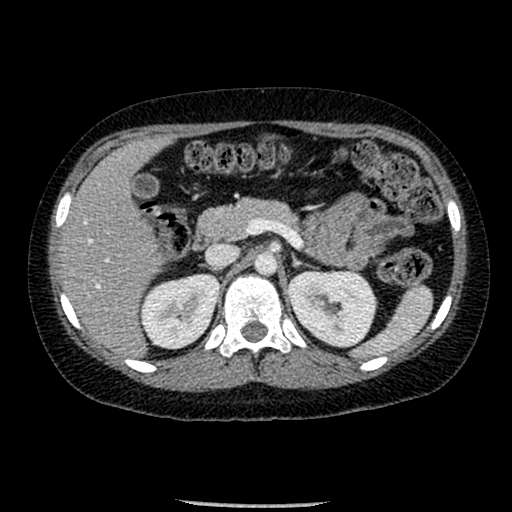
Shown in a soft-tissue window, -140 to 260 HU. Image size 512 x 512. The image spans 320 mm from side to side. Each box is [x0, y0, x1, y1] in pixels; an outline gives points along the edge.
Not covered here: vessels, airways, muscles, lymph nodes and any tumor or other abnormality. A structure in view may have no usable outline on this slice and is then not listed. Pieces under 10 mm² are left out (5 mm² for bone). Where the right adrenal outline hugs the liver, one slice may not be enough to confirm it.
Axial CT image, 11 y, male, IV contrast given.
Outlined structures:
- Spinal canal: [242, 322, 266, 340]
- Liver: outline 154,136 173,139 132,173 130,192 153,233 164,262 144,290 137,307 137,319 147,352 143,357 130,358 98,341 78,317 62,283 59,245 72,204 91,170 115,149
- Gallbladder: [131, 173, 159, 198]
- Spleen: outline 415,282 426,285 432,294 431,311 420,330 408,341 391,351 365,358 353,357 349,353 353,348 371,339 387,326 406,289
- Pancreas: outline 243,197 275,200 285,203 297,218 300,230 297,231 276,219 263,216 254,216 248,219 244,225 246,237 234,241 213,241 211,234 206,229 196,228 197,219 204,210 232,204
- Duodenum: [193, 232, 209, 250]
- Small intestine: outline 349,192 377,198 387,213 406,219 413,229 411,234 391,241 362,269 341,268 314,259 307,253 302,238 302,223 306,215
- Large intestine: [140, 201, 191, 258]; outline 191,141 212,144 278,143 287,147 292,157 285,165 264,171 243,174 201,172 190,168 183,159 184,148; outline 360,139 369,140 383,148 412,157 421,173 433,184 443,208 443,216 432,223 420,223 409,218 384,197 356,170 346,155 349,146; [376, 247, 432, 285]
- Left adrenal gland: [292, 252, 317, 269]
- Right kidney: outline 201,273 214,276 219,284 206,328 195,341 183,347 169,348 156,344 147,336 140,318 146,295 162,283
- Left kidney: outline 336,271 359,274 367,282 375,298 375,312 369,329 361,340 348,347 334,347 308,332 296,317 288,291 290,281 299,274
- Bones: [56, 195, 70, 225]; outline 62,295 68,299 78,321 78,327 75,326 66,315 61,302; [126, 359, 154, 372]; outline 249,276 266,280 272,285 281,309 279,326 281,327 284,320 288,319 303,340 305,344 303,346 290,341 289,350 284,352 272,346 262,346 255,351 249,347 241,347 228,356 220,351 223,340 214,347 206,348 206,343 217,326 223,326 226,331 228,329 225,303 229,288 238,278 with a hole 249,319 257,319 268,328 267,335 255,343 247,341 240,333 240,328; [361, 357, 385, 370]; outline 447,297 451,299 449,309 442,321 434,328 432,327 432,323 442,303; [448, 202, 460, 229]
- Skin surface: outline 258,86 329,88 384,100 420,120 451,152 475,194 489,250 489,295 471,352 449,381 427,395 377,409 317,419 180,421 119,409 86,397 65,380 48,356 34,322 28,295 30,231 50,177 67,152 90,128 126,106 171,94